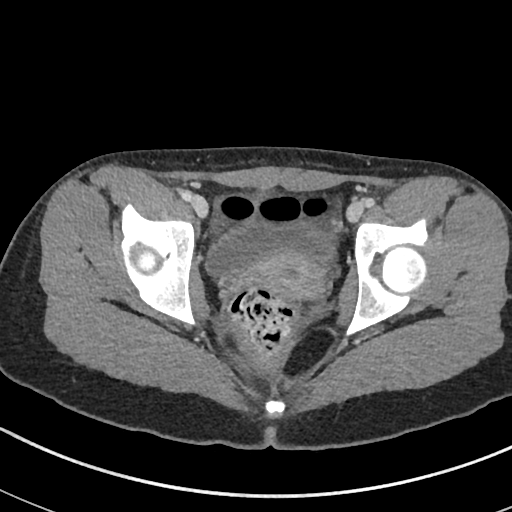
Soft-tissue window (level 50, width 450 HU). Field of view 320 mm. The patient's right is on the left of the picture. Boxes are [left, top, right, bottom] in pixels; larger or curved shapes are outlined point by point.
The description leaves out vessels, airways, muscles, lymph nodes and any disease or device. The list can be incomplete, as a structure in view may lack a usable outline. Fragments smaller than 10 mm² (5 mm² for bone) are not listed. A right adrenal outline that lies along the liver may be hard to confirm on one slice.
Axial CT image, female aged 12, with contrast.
On this slice:
[{"structure": "large intestine", "location": ["outline 227,193 322,196 331,202 331,208 325,215 314,219 277,222 251,218 231,222 221,218 212,205 213,198 216,195"], "area": "11.9 cm²"},
{"structure": "urinary bladder", "location": ["outline 252,222 315,230 327,238 336,257 330,263 322,264 299,253 280,251 266,255 236,273 226,276 210,275 204,268 204,262 213,244 231,229"], "area": "16.8 cm²"},
{"structure": "rectum", "location": ["outline 252,286 269,288 296,303 300,308 299,318 282,355 271,365 265,365 255,357 226,314 230,297"], "area": "15.6 cm²"},
{"structure": "uterus and cervix", "location": ["outline 283,253 306,258 322,269 324,288 319,297 308,301 298,301 262,284 247,284 233,289 231,287 231,282 238,273 256,262"], "area": "11.4 cm²"},
{"structure": "right femoral head", "location": ["[136, 250, 155, 271]"], "area": "1.3 cm²"},
{"structure": "left femoral head", "location": ["[382, 246, 426, 293]"], "area": "6.5 cm²"},
{"structure": "other bones", "location": ["outline 128,204 148,220 179,220 191,224 193,249 187,288 194,321 192,324 157,310 140,297 139,290 128,274 121,247 124,238 122,213 with a hole 143,249 150,250 156,258 156,266 148,272 135,266 137,256", "[266, 401, 284, 412]", "outline 422,219 425,220 427,234 423,245 408,242 390,246 382,252 376,251 368,267 369,274 385,290 399,296 407,295 408,302 401,310 390,316 347,333 354,316 359,292 355,257 358,228 363,223 409,227"]},
{"structure": "skin surface", "location": ["outline 229,146 291,146 439,162 469,174 510,206 510,397 467,417 383,443 291,453 275,449 183,445 146,433 115,429 76,415 2,375 1,254 37,200 66,173 104,154"]}]